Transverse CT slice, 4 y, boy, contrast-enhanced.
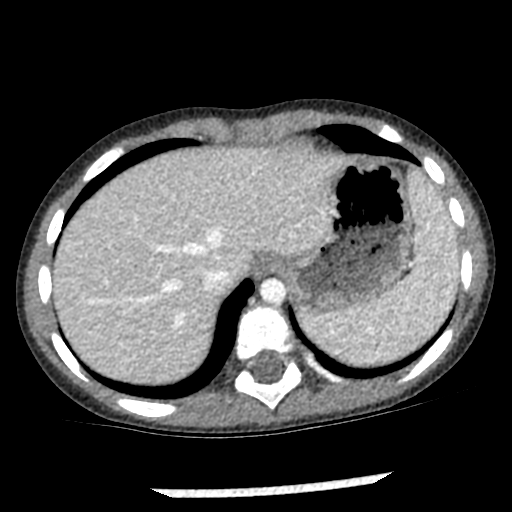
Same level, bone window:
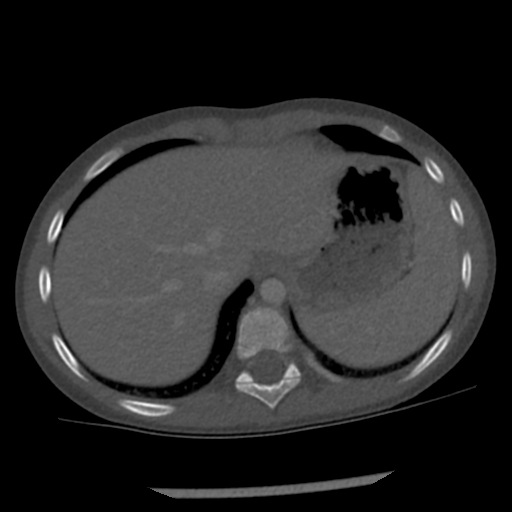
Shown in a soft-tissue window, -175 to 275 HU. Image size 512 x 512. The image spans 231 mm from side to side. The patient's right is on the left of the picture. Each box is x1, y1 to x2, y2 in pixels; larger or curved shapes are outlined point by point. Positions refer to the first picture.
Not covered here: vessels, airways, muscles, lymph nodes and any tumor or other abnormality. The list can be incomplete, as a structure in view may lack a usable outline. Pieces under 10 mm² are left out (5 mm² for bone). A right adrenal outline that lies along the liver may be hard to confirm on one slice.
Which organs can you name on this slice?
Liver, right lung, spinal canal, esophagus, heart, stomach, spleen and left lung.
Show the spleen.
Outline [409, 166, 417, 168, 428, 178, 449, 216, 459, 262, 457, 291, 442, 324, 421, 346, 383, 365, 348, 365, 316, 345, 303, 331, 297, 317, 303, 313, 336, 312, 371, 302, 391, 290, 410, 271, 414, 259, 415, 227, 407, 188]; about 25.9 cm² on this slice.
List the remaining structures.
Liver: outline [214, 145, 269, 146, 326, 157, 343, 153, 344, 160, 327, 184, 328, 226, 323, 237, 313, 249, 298, 257, 255, 256, 240, 280, 220, 266, 209, 267, 203, 273, 203, 289, 221, 302, 207, 351, 187, 375, 166, 383, 146, 384, 124, 381, 99, 372, 74, 350, 56, 311, 54, 265, 66, 227, 92, 196, 127, 170, 171, 151]; about 88.5 cm² on this slice
Right lung: outline [163, 140, 179, 140, 190, 142, 186, 145, 178, 145, 176, 147, 170, 147, 168, 149, 158, 151, 152, 155, 149, 155, 128, 165, 106, 181, 104, 181, 72, 211, 73, 205, 80, 193, 97, 176, 117, 160, 137, 148]; x1=106 y1=381 x2=132 y2=390; outline [245, 280, 252, 284, 253, 289, 239, 310, 235, 323, 235, 338, 219, 370, 198, 389, 178, 397, 159, 397, 152, 389, 147, 392, 142, 391, 141, 389, 165, 388, 179, 384, 195, 374, 203, 366, 212, 350, 222, 305]; about 8.0 cm² on this slice
Spinal canal: x1=250 y1=350 x2=283 y2=382
Esophagus: x1=251 y1=256 x2=287 y2=279; about 1.4 cm² on this slice
Heart: x1=286 y1=135 x2=336 y2=155; about 1.6 cm² on this slice
Stomach: outline [353, 156, 383, 160, 403, 180, 411, 219, 407, 269, 396, 284, 366, 302, 326, 312, 300, 309, 294, 303, 288, 279, 291, 262, 312, 253, 326, 237, 331, 221, 328, 187, 339, 168]; about 26.4 cm² on this slice
Left lung: x1=317 y1=353 x2=347 y2=373; outline [335, 124, 346, 124, 349, 126, 357, 126, 362, 128, 387, 142, 400, 146, 411, 155, 412, 159, 410, 160, 402, 157, 382, 155, 378, 153, 368, 153, 366, 151, 347, 151, 321, 131, 322, 127]; about 3.8 cm² on this slice
Skeleton: x1=37 y1=266 x2=52 y2=302; x1=46 y1=209 x2=63 y2=244; outline [53, 333, 60, 337, 76, 360, 80, 372, 87, 379, 87, 381, 78, 377, 60, 357, 52, 341]; x1=84 y1=148 x2=122 y2=180; x1=118 y1=399 x2=175 y2=417; outline [291, 362, 293, 362, 298, 369, 300, 373, 300, 380, 295, 386, 283, 395, 273, 408, 271, 408, 258, 398, 239, 391, 235, 386, 236, 378, 243, 371, 247, 372, 258, 384, 271, 385, 277, 383, 282, 378, 288, 364]; x1=237 y1=307 x2=291 y2=358; outline [309, 355, 311, 359, 320, 368, 340, 380, 333, 381, 323, 373, 318, 371, 308, 362, 307, 358]; x1=379 y1=125 x2=401 y2=141; outline [447, 330, 451, 330, 452, 334, 451, 339, 445, 349, 416, 376, 401, 381]; x1=424 y1=157 x2=444 y2=183; x1=449 y1=198 x2=464 y2=226; x1=460 y1=251 x2=472 y2=289
Outer skin contour: outline [298, 99, 340, 100, 393, 114, 436, 141, 470, 180, 491, 229, 494, 275, 483, 319, 465, 352, 432, 384, 393, 407, 342, 423, 292, 431, 171, 433, 111, 421, 79, 405, 49, 378, 34, 357, 20, 327, 16, 306, 16, 278, 22, 246, 34, 215, 49, 190, 91, 146, 138, 120, 182, 108, 253, 108]